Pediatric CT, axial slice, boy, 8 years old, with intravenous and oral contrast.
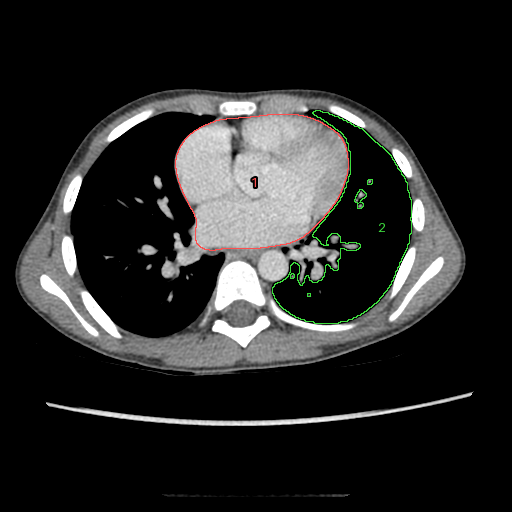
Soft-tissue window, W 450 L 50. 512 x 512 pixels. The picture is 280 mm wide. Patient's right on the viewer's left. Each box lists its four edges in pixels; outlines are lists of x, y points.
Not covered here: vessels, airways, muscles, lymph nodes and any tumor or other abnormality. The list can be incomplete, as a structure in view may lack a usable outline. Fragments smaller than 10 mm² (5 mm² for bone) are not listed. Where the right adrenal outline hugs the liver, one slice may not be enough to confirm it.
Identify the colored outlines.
1: heart
2: left lung
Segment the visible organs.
- Right lung: outline (168, 112) (208, 116) (210, 119) (192, 129) (179, 142) (173, 155) (175, 181) (193, 215) (193, 222) (184, 230) (188, 236) (186, 243) (179, 231) (171, 233) (173, 256) (163, 257) (159, 273) (168, 284) (180, 275) (183, 268) (198, 262) (203, 256) (220, 254) (223, 260) (209, 298) (197, 316) (172, 333) (153, 337) (119, 325) (86, 286) (74, 246) (72, 211) (86, 175) (101, 154) (131, 128) with a hole (155, 173) (162, 178) (164, 186) (160, 190) (153, 186) (151, 180) with a hole (164, 194) (170, 200) (169, 205) (176, 218) (174, 222) (166, 218) (155, 203) (155, 199) with a hole (142, 243) (151, 243) (159, 251) (153, 256) (132, 256) with a hole (171, 289) (174, 291) (172, 301) (159, 306)
- Heart: outline (267, 114) (307, 116) (338, 133) (348, 158) (341, 192) (324, 217) (295, 241) (260, 248) (204, 249) (196, 243) (196, 219) (178, 182) (175, 168) (178, 149) (190, 133) (215, 120)
- Spinal canal: outline (236, 300) (243, 300) (249, 303) (254, 309) (252, 320) (246, 325) (232, 325) (226, 317) (227, 307)
- Esophagus: left=227, top=250, right=254, bottom=261
- Left lung: outline (315, 110) (328, 112) (362, 128) (382, 146) (404, 176) (411, 199) (409, 243) (391, 284) (366, 311) (338, 323) (314, 323) (295, 317) (279, 305) (272, 293) (274, 284) (288, 275) (293, 262) (299, 265) (297, 279) (301, 285) (306, 275) (316, 282) (324, 275) (326, 264) (334, 270) (338, 268) (340, 248) (355, 250) (360, 246) (355, 242) (340, 242) (336, 233) (327, 238) (328, 245) (321, 244) (312, 236) (340, 199) (350, 173) (346, 139) (314, 115) (312, 112) with a hole (360, 189) (366, 195) (358, 203) (354, 200)
- Bones: outline (43, 274) (48, 276) (63, 291) (74, 309) (86, 322) (96, 330) (98, 333) (97, 335) (95, 336) (91, 334) (82, 325) (72, 310) (62, 299) (48, 292) (42, 287) (40, 283) (40, 277); outline (65, 237) (68, 237) (71, 240) (75, 254) (75, 267) (71, 274) (68, 273) (65, 268) (61, 252) (62, 241); outline (77, 176) (80, 178) (81, 182) (75, 201) (73, 206) (68, 211) (64, 211) (63, 199) (65, 193) (71, 181); outline (83, 292) (88, 293) (110, 319) (116, 331) (119, 334) (119, 337) (111, 335) (94, 319) (83, 302); outline (148, 110) (150, 110) (151, 113) (146, 118) (131, 126) (117, 137) (111, 140) (108, 139) (110, 132) (115, 127) (135, 115); outline (262, 315) (267, 317) (269, 324) (258, 332) (244, 347) (229, 336) (218, 331) (214, 331) (212, 329) (217, 320) (222, 320) (233, 328) (251, 326); outline (235, 261) (244, 262) (255, 271) (265, 300) (262, 305) (257, 305) (245, 299) (235, 299) (223, 308) (216, 309) (214, 302) (220, 274) (228, 264); outline (232, 101) (252, 102) (255, 105) (255, 109) (249, 114) (241, 113) (226, 115) (222, 113) (220, 111) (220, 106) (225, 102); outline (271, 301) (283, 313) (291, 318) (302, 322) (322, 326) (342, 325) (350, 327) (335, 331) (322, 331) (297, 325) (281, 319) (277, 316) (273, 311); left=330, top=106, right=364, bottom=126; outline (439, 257) (443, 259) (443, 263) (439, 271) (419, 288) (412, 296) (401, 313) (395, 319) (390, 320) (390, 316) (400, 306) (407, 293) (413, 287) (420, 276) (432, 262); left=392, top=149, right=411, bottom=176; outline (411, 248) (415, 250) (415, 257) (411, 269) (401, 287) (394, 295) (392, 295) (394, 281) (400, 265) (407, 252); left=412, top=199, right=424, bottom=230
- Skin surface: outline (173, 89) (228, 92) (317, 90) (343, 96) (378, 114) (409, 145) (457, 232) (463, 247) (464, 267) (456, 286) (423, 318) (386, 339) (331, 359) (257, 372) (196, 375) (154, 371) (97, 353) (59, 332) (29, 306) (18, 289) (16, 265) (22, 248) (88, 133) (125, 104)